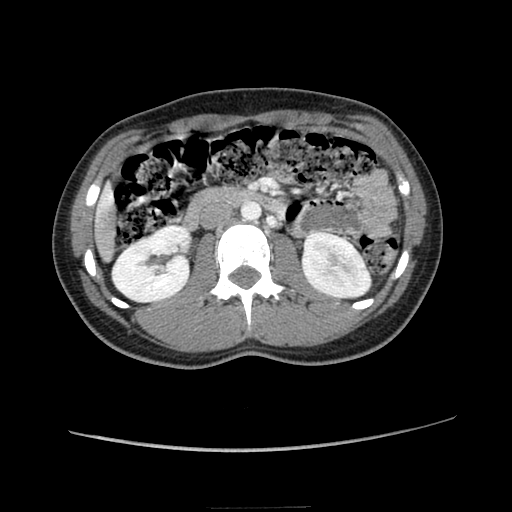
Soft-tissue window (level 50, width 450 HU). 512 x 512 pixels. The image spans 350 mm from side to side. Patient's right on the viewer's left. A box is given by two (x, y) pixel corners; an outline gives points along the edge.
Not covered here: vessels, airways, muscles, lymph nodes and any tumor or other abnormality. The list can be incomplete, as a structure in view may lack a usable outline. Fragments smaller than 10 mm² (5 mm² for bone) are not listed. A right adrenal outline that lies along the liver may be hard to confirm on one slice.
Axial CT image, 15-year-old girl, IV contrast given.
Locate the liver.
At (94, 181)-(115, 262).
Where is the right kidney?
Outline (168, 226) (181, 226) (190, 235) (189, 249) (182, 253) (189, 264) (187, 280) (176, 292) (165, 298) (149, 302) (130, 299) (113, 282) (114, 264) (130, 246).
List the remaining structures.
- Large intestine: outline (252, 123) (353, 138) (370, 145) (380, 165) (373, 171) (343, 181) (330, 180) (306, 186) (282, 169) (271, 169) (237, 185) (220, 183) (210, 173) (201, 183) (188, 189) (186, 206) (179, 220) (120, 249) (116, 248) (113, 188) (125, 157) (163, 140) (183, 138) (195, 132) (218, 134); (356, 233)-(399, 274)
- Duodenum: outline (215, 187) (239, 188) (264, 196) (282, 197) (287, 199) (287, 202) (284, 207) (283, 215) (280, 218) (275, 213) (252, 199) (247, 199) (238, 205) (232, 205) (222, 200) (214, 200) (206, 204) (200, 210) (197, 228) (187, 228) (184, 225) (184, 220) (193, 198) (198, 193)
- Spinal canal: (232, 266)-(257, 287)
- Small intestine: outline (271, 171) (286, 172) (295, 183) (285, 184) (273, 177) (266, 175) (268, 172); outline (380, 169) (387, 172) (387, 181) (394, 193) (397, 207) (397, 218) (389, 223) (392, 229) (390, 233) (378, 237) (365, 232) (343, 234) (315, 230) (298, 238) (287, 232) (285, 210) (290, 201) (315, 198) (353, 199) (356, 197) (350, 188) (353, 180)
- Left kidney: outline (315, 232) (336, 235) (355, 248) (370, 277) (370, 285) (364, 293) (354, 297) (336, 297) (324, 293) (310, 284) (302, 268) (302, 256) (306, 238)
- Bones: (84, 250)-(96, 275); (86, 184)-(99, 205); (111, 297)-(128, 307); outline (237, 224) (253, 225) (263, 233) (270, 250) (268, 266) (271, 279) (282, 287) (277, 293) (277, 299) (272, 294) (266, 298) (256, 292) (252, 295) (249, 324) (239, 294) (224, 299) (218, 298) (211, 292) (219, 279) (218, 242) (227, 229) with a hole (241, 264) (247, 264) (261, 274) (261, 277) (249, 289) (241, 288) (228, 279) (228, 274); (352, 299)-(373, 309); (395, 251)-(408, 277); (399, 181)-(409, 194)
- Skin surface: outline (267, 87) (311, 90) (368, 104) (390, 118) (417, 150) (435, 185) (443, 222) (439, 262) (421, 303) (405, 326) (380, 348) (354, 359) (324, 365) (299, 365) (246, 355) (208, 367) (181, 369) (141, 361) (113, 349) (98, 338) (80, 317) (54, 265) (54, 219) (74, 168) (92, 143) (124, 118) (199, 92)